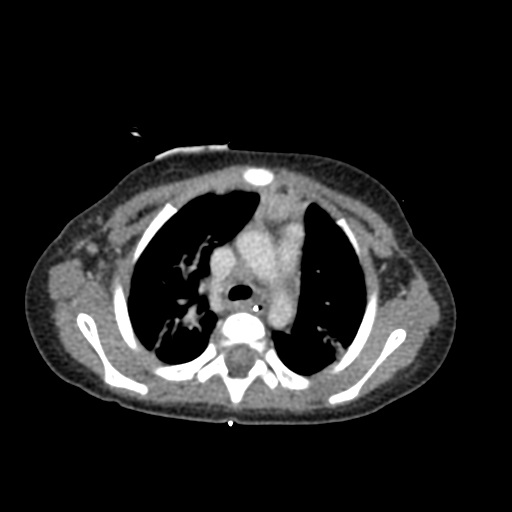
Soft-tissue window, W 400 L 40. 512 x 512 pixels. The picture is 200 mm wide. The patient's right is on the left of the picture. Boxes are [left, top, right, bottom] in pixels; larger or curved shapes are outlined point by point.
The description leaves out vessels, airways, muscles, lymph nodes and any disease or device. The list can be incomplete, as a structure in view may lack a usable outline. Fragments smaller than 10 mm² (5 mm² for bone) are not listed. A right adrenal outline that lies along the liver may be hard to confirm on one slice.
Transverse CT slice, boy under 2 years old, with intravenous and bladder contrast.
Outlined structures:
Spinal canal: [225, 343, 254, 374]
Right lung: outline 232,192 254,194 257,197 255,209 233,236 223,242 214,242 207,259 207,273 197,280 192,297 194,301 190,297 177,297 174,301 186,307 184,313 173,317 170,325 165,324 152,347 147,347 134,330 128,308 136,264 156,234 189,202 207,194 221,197 with a hole 204,240 208,245 200,251 199,266 184,281 177,264 184,254 189,263; outline 207,311 212,312 216,318 213,327 207,334 207,343 198,355 192,359 179,363 171,363 159,357 158,350 162,345 166,334 171,339 177,332 181,330 191,331 196,329 200,331 202,329 200,321; about 15.7 cm² on this slice
Left lung: outline 312,204 326,211 347,237 363,273 366,295 363,315 351,342 345,346 333,342 334,359 319,371 304,375 293,371 280,359 272,335 276,331 287,332 294,321 302,274 304,216; about 14.2 cm² on this slice
Thymus: [255, 191, 307, 221]; about 1.9 cm² on this slice
Esophagus: [229, 298, 267, 315]
Skeleton: outline 81,313 87,314 94,321 101,348 108,362 114,369 126,378 129,378 139,384 143,384 147,388 147,391 144,394 133,389 111,385 105,380 105,368 102,359 95,348 82,333 77,324 77,317; outline 119,287 123,294 127,310 127,317 129,319 129,324 136,345 134,348 129,346 125,341 120,332 116,320 114,311 114,296 116,290; outline 167,204 175,208 176,210 161,224 139,254 134,258 134,254 144,233 153,220; outline 210,344 213,344 215,348 215,355 201,366 203,368 222,355 228,371 226,375 229,378 246,378 257,360 261,360 267,370 275,375 276,373 265,357 272,350 286,368 308,382 307,386 294,389 285,387 278,380 277,384 271,388 259,374 246,387 239,401 234,402 224,379 219,373 214,373 204,381 200,381 196,371 189,379 183,380 166,379 156,372 158,368 191,362 199,357; [222, 312, 264, 351]; [244, 169, 272, 185]; outline 396,329 402,329 405,332 404,340 387,355 375,368 362,384 357,394 350,399 331,403 329,399 332,396 349,389 355,385 368,372 380,356 390,334; outline 372,297 375,298 375,312 370,332 359,353 353,360 342,369 335,371 335,367 341,361 354,341; [338, 219, 357, 248]
Outer skin contour: outline 195,144 320,154 352,164 379,181 396,200 415,235 438,264 453,297 453,338 438,369 422,385 376,411 334,423 315,424 230,424 173,419 98,398 54,372 38,350 27,319 27,286 35,264 74,217 127,174 166,151